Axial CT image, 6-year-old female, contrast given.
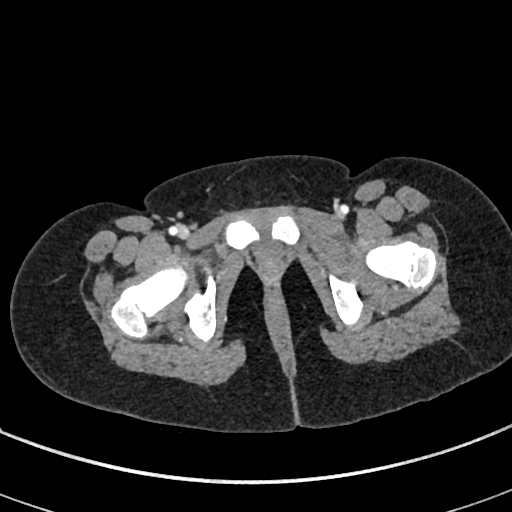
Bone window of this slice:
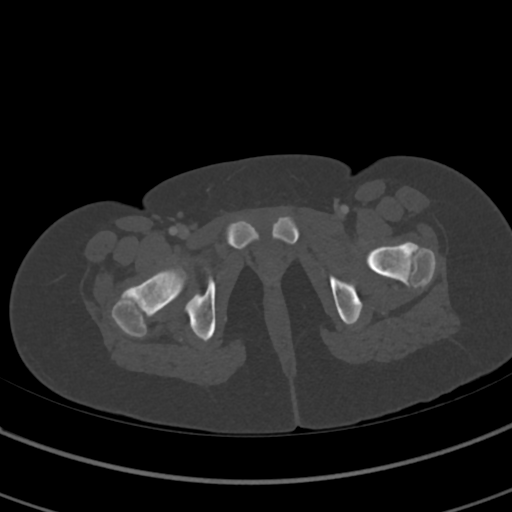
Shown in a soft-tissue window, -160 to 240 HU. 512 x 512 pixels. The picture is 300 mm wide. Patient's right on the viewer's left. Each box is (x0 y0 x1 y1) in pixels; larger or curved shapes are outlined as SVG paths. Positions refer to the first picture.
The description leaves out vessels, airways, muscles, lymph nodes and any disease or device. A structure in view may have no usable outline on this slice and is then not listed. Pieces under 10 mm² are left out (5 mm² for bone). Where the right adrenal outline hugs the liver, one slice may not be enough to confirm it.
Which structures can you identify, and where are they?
Urinary bladder: (251 239 283 259). The right proximal femur is at outline M173 266L181 267L186 274L185 284L180 293L151 316H143L147 332L142 337L137 338L128 334L113 319L111 315L112 307L126 288L139 284L152 275Z. Left proximal femur: (366 241 435 288). Other bones at outline M210 276L215 283L216 325L212 336L204 341L198 337L190 327L189 316L184 308L187 302L196 293L200 295H203L205 293L208 286V278Z; (226 220 258 249); (272 216 299 244); (329 275 362 324). Skin surface at outline M285 154L329 158L354 170L389 157L423 158L455 170L476 185L510 222V360L433 400L394 413L342 427L295 429L250 437L148 423L99 411L62 397L32 373L14 341L10 299L24 258L50 226L70 212L90 204H137L162 182L191 170L246 158Z.